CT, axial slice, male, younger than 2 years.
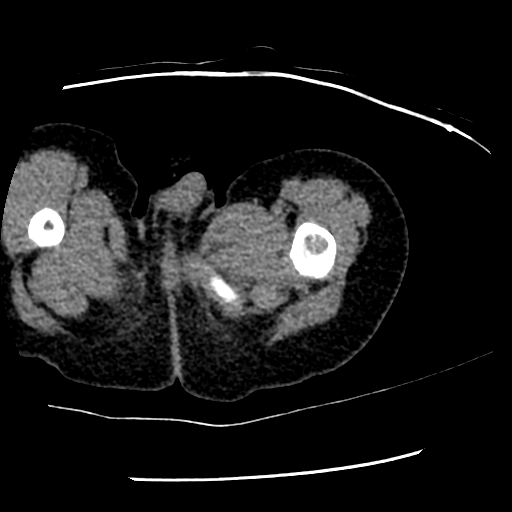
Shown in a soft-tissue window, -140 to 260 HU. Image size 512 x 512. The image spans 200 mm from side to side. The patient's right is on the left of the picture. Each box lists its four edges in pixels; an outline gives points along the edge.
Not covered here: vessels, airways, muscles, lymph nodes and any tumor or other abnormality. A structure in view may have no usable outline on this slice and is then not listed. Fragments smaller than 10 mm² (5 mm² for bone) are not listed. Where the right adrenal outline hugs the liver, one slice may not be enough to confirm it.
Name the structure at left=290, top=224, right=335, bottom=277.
Upper left femur.
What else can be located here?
- Remaining bones: left=27, top=208, right=64, bottom=246; left=211, top=278, right=235, bottom=301
- Body surface (skin): outline (50, 124) (90, 128) (113, 143) (137, 185) (132, 209) (136, 216) (145, 212) (151, 193) (165, 184) (166, 175) (176, 166) (186, 167) (204, 178) (219, 205) (224, 201) (226, 187) (231, 181) (247, 168) (273, 156) (306, 148) (323, 148) (358, 158) (389, 185) (401, 207) (407, 228) (407, 261) (403, 277) (381, 324) (365, 346) (336, 369) (300, 383) (233, 401) (212, 401) (178, 389) (128, 391) (96, 387) (75, 381) (35, 359) (19, 345) (1, 309) (5, 304) (0, 271) (5, 204) (1, 200) (8, 191) (29, 140)